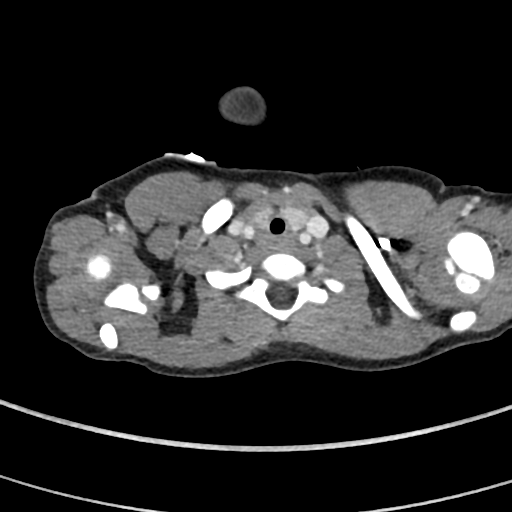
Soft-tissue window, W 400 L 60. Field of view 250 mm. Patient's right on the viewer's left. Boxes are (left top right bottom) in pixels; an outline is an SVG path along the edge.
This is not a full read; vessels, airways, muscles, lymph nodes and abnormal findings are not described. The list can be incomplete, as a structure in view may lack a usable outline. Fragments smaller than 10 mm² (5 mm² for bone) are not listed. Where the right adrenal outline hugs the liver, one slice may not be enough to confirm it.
Transverse CT slice, male, 4 years old, contrast given.
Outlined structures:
[{"structure": "spinal canal", "location": ["(266 280 296 308)"]},
{"structure": "esophagus", "location": ["(275 237 295 251)"]},
{"structure": "bones", "location": ["(88 256 110 278)", "(99 323 117 348)", "(105 283 146 313)", "(142 286 159 299)", "(202 199 232 233)", "(206 267 251 288)", "outline M256 279H262L267 283V287L264 293L269 304L276 310H288L293 306L299 292L298 284L302 281H305L312 287L324 290L327 294V298L322 303L308 300L285 319H280L265 311L255 303L238 295L245 288L250 286Z", "(263 254 304 279)", "(325 279 343 292)", "outline M349 217L355 219L369 234L407 301L417 314L416 316H411L404 312L386 293L366 261L350 231L347 223V219Z", "(378 237 390 250)", "(446 232 494 293)", "(451 311 475 330)"]},
{"structure": "skin surface", "location": ["outline M171 153L193 154L229 166L311 172L379 165L406 166L454 184L510 191V331L415 365L376 372L351 371L308 362H282L218 377L180 378L161 375L130 363L104 361L82 354L52 333L36 301L34 266L46 227L59 210L105 182Z", "(226 91 261 121)"]}]